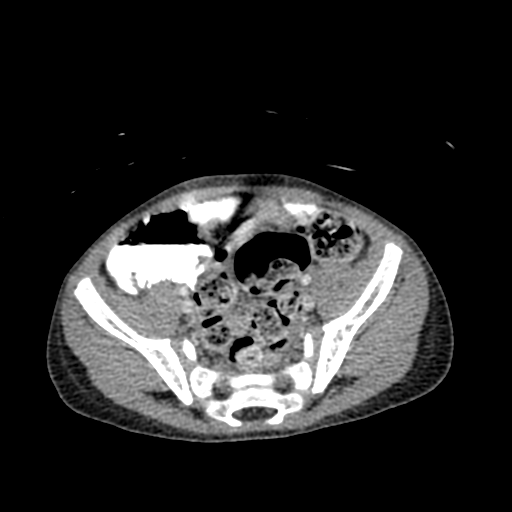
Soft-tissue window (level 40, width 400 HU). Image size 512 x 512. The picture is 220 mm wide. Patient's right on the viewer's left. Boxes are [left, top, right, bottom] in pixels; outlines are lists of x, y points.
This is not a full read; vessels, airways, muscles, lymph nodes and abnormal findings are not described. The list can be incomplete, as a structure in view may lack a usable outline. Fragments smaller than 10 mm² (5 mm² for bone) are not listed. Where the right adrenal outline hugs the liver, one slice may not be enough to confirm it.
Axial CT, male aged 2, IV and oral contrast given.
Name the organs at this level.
Large intestine and small intestine.
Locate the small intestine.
Outline 220,194 290,199 319,204 323,207 309,212 294,223 269,228 206,228 198,225 184,207 198,200.
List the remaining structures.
Large intestine: outline 180,208 196,226 207,231 286,228 299,224 314,212 333,208 362,226 366,243 350,261 312,261 306,266 299,277 303,304 302,333 296,353 278,367 244,370 209,354 202,347 197,336 198,318 191,300 192,292 186,285 163,281 143,296 133,299 110,289 102,277 101,269 108,254 127,229 152,213
Skeleton: outline 84,278 89,278 105,304 137,334 150,339 169,339 170,346 185,373 192,397 191,403 186,404 177,396 144,355 103,328 89,315 74,293 79,282; [182, 340, 195, 360]; outline 197,366 213,371 218,375 211,384 209,395 205,397 199,397 195,394 190,385 190,374; outline 246,374 271,376 271,383 264,387 282,396 293,393 298,394 302,400 300,408 286,413 282,420 276,424 269,423 268,420 278,410 275,407 265,405 249,405 234,410 231,416 240,422 238,426 232,426 209,414 207,411 209,402 224,402 228,400 238,390 232,386 230,380; [286, 362, 311, 390]; [304, 334, 313, 357]; outline 388,243 394,244 402,252 389,291 383,301 356,330 337,371 323,390 312,392 324,336 323,326 346,313 354,305 378,268
Outer skin contour: outline 241,173 277,173 315,182 372,210 408,235 431,266 449,309 453,349 445,375 425,394 396,407 347,423 270,439 232,442 167,439 128,431 72,409 56,390 47,364 50,321 60,287 71,267 108,228 168,188 201,176